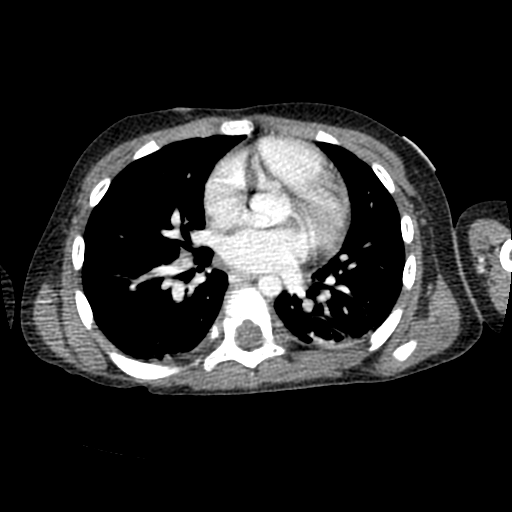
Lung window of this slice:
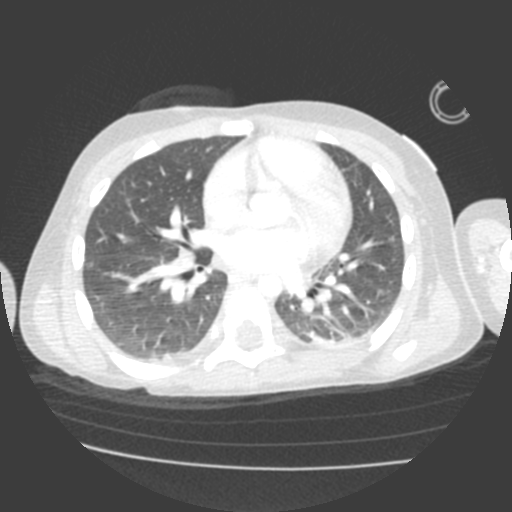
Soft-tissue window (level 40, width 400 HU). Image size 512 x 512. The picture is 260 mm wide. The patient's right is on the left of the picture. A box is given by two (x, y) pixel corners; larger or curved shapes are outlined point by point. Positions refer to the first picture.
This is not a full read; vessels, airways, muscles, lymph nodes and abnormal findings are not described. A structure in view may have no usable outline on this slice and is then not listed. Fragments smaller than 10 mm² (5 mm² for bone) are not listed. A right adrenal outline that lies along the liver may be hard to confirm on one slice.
Transverse CT slice, female, 5 years old, contrast-enhanced.
Anatomy:
- Spinal canal: outline (244, 322) (248, 322) (254, 325) (260, 331) (261, 339) (255, 345) (242, 346) (236, 340) (236, 331) (238, 327)
- Right lung: outline (212, 136) (237, 136) (240, 139) (216, 160) (203, 182) (203, 226) (188, 229) (184, 235) (183, 227) (190, 220) (176, 205) (169, 216) (170, 226) (157, 230) (167, 240) (180, 243) (177, 256) (165, 262) (161, 259) (135, 277) (119, 272) (111, 275) (127, 282) (128, 293) (138, 290) (144, 282) (159, 280) (159, 289) (168, 292) (174, 304) (180, 304) (188, 301) (217, 270) (227, 278) (219, 308) (204, 335) (191, 348) (182, 347) (163, 353) (153, 350) (144, 357) (130, 353) (99, 326) (84, 290) (84, 235) (88, 221) (115, 178) (133, 162) (176, 142); (194, 248)-(212, 269)
- Left lung: outline (284, 294) (290, 298) (295, 297) (300, 302) (300, 309) (305, 315) (311, 319) (319, 319) (325, 322) (325, 324) (329, 328) (329, 336) (323, 337) (313, 330) (305, 331) (303, 333) (305, 335) (303, 338) (294, 333) (285, 324) (274, 306) (276, 300); outline (322, 144) (343, 148) (366, 164) (391, 197) (399, 216) (403, 244) (399, 292) (387, 314) (359, 335) (344, 330) (337, 322) (334, 324) (332, 320) (335, 317) (328, 304) (334, 291) (350, 298) (354, 296) (350, 288) (339, 283) (334, 273) (328, 270) (330, 265) (338, 260) (350, 271) (358, 263) (351, 261) (342, 250) (352, 224) (348, 186)
- Heart: outline (266, 137) (292, 138) (319, 150) (338, 172) (347, 193) (348, 217) (339, 242) (328, 254) (301, 269) (269, 271) (239, 267) (217, 252) (208, 235) (204, 190) (212, 171) (232, 150)
- Esophagus: (239, 274)-(249, 281)
- Skeleton: (72, 237)-(83, 269); outline (77, 292) (80, 292) (85, 297) (91, 310) (91, 321) (90, 326) (88, 328) (83, 323) (77, 310) (75, 300); (90, 178)-(109, 205); outline (112, 354) (117, 354) (143, 363) (153, 364) (164, 368) (171, 373) (155, 379) (137, 378) (121, 369) (113, 360) (111, 356); (134, 141)-(158, 158); outline (245, 288) (254, 288) (263, 299) (269, 315) (272, 337) (269, 341) (257, 324) (250, 319) (244, 319) (235, 328) (234, 341) (236, 346) (243, 351) (250, 352) (261, 348) (267, 343) (272, 343) (283, 351) (278, 355) (263, 359) (253, 367) (246, 366) (234, 359) (226, 359) (217, 362) (207, 370) (204, 367) (206, 358) (222, 344) (225, 337) (223, 322) (227, 317) (231, 316) (226, 312) (229, 300) (234, 291); (212, 328)-(217, 337); (222, 120)-(252, 134); (316, 131)-(336, 143); outline (398, 309) (400, 310) (401, 314) (399, 321) (393, 331) (383, 343) (375, 349) (371, 349) (373, 343) (372, 335) (374, 332) (395, 310); (372, 164)-(394, 192); (394, 341)-(415, 360); (401, 216)-(413, 242); (402, 255)-(416, 287); (499, 239)-(511, 271)
- Outer skin contour: outline (278, 102) (332, 104) (368, 116) (410, 140) (429, 159) (447, 200) (454, 208) (462, 210) (481, 202) (495, 202) (510, 212) (510, 304) (501, 320) (460, 355) (410, 375) (375, 383) (354, 382) (243, 395) (165, 395) (134, 387) (112, 387) (61, 369) (39, 357) (28, 345) (6, 297) (1, 293) (1, 278) (13, 283) (26, 272) (64, 185) (88, 145) (109, 126) (134, 114) (166, 108) (238, 109)